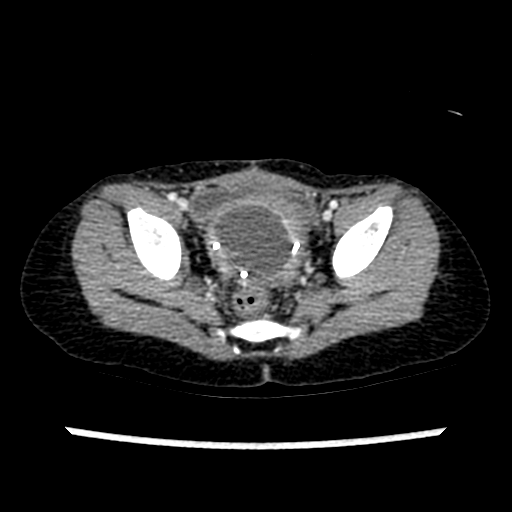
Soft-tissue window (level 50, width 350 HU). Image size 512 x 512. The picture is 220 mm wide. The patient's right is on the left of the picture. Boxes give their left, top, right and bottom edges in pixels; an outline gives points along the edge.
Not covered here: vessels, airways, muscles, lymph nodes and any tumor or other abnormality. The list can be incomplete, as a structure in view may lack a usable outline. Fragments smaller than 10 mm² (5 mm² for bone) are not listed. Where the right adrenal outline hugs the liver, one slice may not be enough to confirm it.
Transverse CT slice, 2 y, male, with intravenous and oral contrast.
Outlined structures:
The urinary bladder is at outline (246, 186) (260, 188) (294, 188) (300, 190) (305, 194) (309, 202) (309, 211) (306, 215) (301, 216) (288, 201) (249, 194) (224, 203) (201, 219) (197, 219) (193, 215) (191, 201) (195, 195) (201, 192) (229, 190); about 3.4 cm² on this slice. Rectum at left=231, top=287, right=270, bottom=319; about 1.9 cm² on this slice. Prostate at outline (246, 197) (287, 203) (301, 218) (305, 240) (303, 256) (293, 276) (280, 286) (264, 288) (237, 281) (222, 273) (208, 253) (205, 229) (209, 218) (218, 209); about 13.5 cm² on this slice. The skeleton is at outline (138, 207) (146, 213) (167, 222) (179, 239) (180, 264) (178, 270) (169, 279) (162, 279) (154, 275) (138, 257) (128, 222) (128, 212); left=217, top=330, right=224, bottom=337; left=231, top=320, right=299, bottom=341; left=274, top=346, right=281, bottom=353; outline (385, 206) (391, 209) (392, 217) (387, 233) (377, 253) (357, 273) (349, 277) (340, 277) (336, 273) (332, 262) (338, 242) (352, 226) (366, 218) (379, 207). Outer skin contour: outline (262, 158) (296, 160) (342, 174) (391, 176) (426, 194) (459, 228) (485, 276) (489, 312) (480, 332) (466, 346) (447, 357) (374, 377) (309, 387) (221, 389) (83, 361) (63, 351) (31, 322) (20, 293) (22, 271) (30, 248) (46, 223) (90, 186) (115, 174) (177, 162).